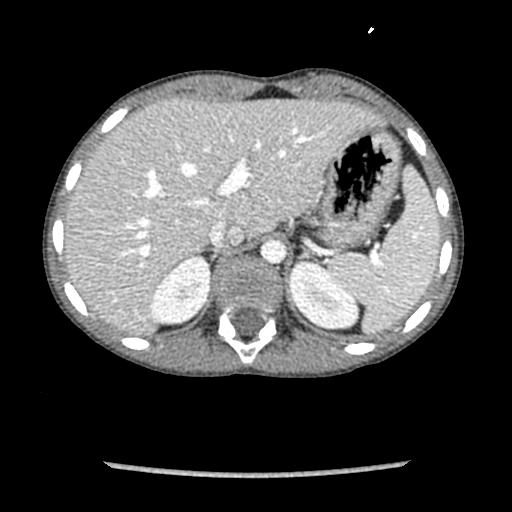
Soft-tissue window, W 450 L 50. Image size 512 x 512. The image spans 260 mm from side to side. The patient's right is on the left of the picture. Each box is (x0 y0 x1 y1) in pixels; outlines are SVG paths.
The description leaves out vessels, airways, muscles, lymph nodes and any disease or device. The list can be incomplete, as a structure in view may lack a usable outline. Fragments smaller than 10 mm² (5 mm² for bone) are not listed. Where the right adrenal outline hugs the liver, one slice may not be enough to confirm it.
CT, axial slice, male, 8 years old, with intravenous and oral contrast.
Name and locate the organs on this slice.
Spinal canal: (232 306 262 336)
Liver: outline M180 94L220 95L240 100L353 98L377 108L386 117L387 125H375L355 133L332 154L323 169L318 196L298 215L235 245H212L174 264L149 296L148 313L154 330L148 336L138 337L99 320L72 280L65 254L68 206L88 158L98 143L137 110L162 98Z
Spleen: outline M408 164L424 182L436 209L439 239L435 264L417 300L385 327L365 334L363 322L367 307L350 294L329 264L342 254L371 256L382 248L392 226L406 210L402 179Z
Stomach: outline M377 126L392 131L402 148L399 182L387 215L376 235L363 245L351 248L322 245L314 234L318 208L325 192L326 166L353 136Z
Right kidney: outline M195 256L202 257L209 270V290L204 304L194 316L185 321L174 324L154 322L151 318V299L155 289L174 268Z
Left kidney: outline M303 262L321 267L357 305L358 315L350 325L346 327L320 325L310 319L298 307L292 296L291 275L293 268Z
Bones: (52 220 64 252); (64 283 87 315); (66 163 81 190); (101 108 127 132); (122 337 148 350); outline M224 314L232 325L235 332V335L232 339L237 340L245 345L257 341L259 339L258 334L260 330L269 321H273L275 326V333L271 336V339L255 354V357L250 363L243 362L235 349L218 332L220 318Z; (345 342 374 354); (403 302 430 332); (407 128 425 154); (435 188 448 216); (439 241 451 273)
Skin surface: outline M304 68L347 72L387 93L417 121L445 165L461 211L464 246L457 285L438 320L391 357L346 373L318 378L172 375L132 363L92 340L56 302L46 278L42 254L44 220L50 196L66 159L80 138L120 97L165 76L194 70L271 76Z